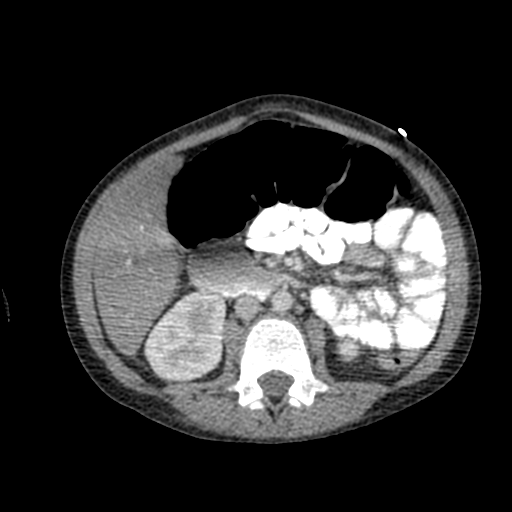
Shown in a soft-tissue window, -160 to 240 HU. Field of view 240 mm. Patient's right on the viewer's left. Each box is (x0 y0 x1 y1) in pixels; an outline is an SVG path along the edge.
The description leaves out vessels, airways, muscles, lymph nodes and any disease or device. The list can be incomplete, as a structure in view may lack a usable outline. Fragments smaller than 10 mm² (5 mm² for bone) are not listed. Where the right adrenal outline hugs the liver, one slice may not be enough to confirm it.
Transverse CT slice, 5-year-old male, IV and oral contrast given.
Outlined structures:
| Organ or tissue | Where |
|---|---|
| Liver | outline M176 148L184 153V159L165 188L163 214L171 236L179 246L177 287L138 350L127 355L110 338L98 310L92 273L96 235L102 217L117 193L145 166Z |
| Duodenum | outline M214 245L239 248L261 264L294 274L304 281V285L300 288L279 285L264 301L250 295L225 297L209 289L197 287L190 280L188 261L196 250Z |
| Small intestine | outline M278 202L317 208L328 218L347 223L375 220L395 207L429 210L439 224L447 262L443 311L432 340L423 348L398 346L376 349L353 337H340L315 312L309 296L314 286L330 283L328 265L301 247L268 255L251 251L244 242L245 233L257 215Z |
| Large intestine | outline M259 119L321 126L366 142L394 158L421 186L423 197L416 206L393 205L375 219L356 222L331 219L317 205L303 207L275 201L257 214L238 241L206 243L189 250L170 229L168 195L172 178L195 154L226 134Z; (374 350 418 372) |
| Right kidney | outline M190 293L215 294L225 303L221 359L210 371L193 379H167L152 369L144 345L164 314Z |
| Left kidney | (338 338 362 362) |
| Bones | outline M267 319L284 320L295 327L303 341L313 377L326 386L323 391L317 390L314 393L309 405L300 402L296 406L290 403L291 396L288 391L294 378L280 369H271L257 378L256 381L262 390V396L258 400L261 407L252 409L249 404L243 406L239 402L240 394L234 386L240 379L241 360L247 337L254 326Z |
| Skin surface | outline M270 94L308 97L365 116L401 132L435 162L459 196L473 229L481 279L479 315L470 349L454 376L431 395L397 413L351 431L307 441L241 443L208 440L149 419L108 396L92 380L72 346L64 322L60 296L62 256L68 233L82 204L97 183L122 159L156 137L188 122L236 102Z |